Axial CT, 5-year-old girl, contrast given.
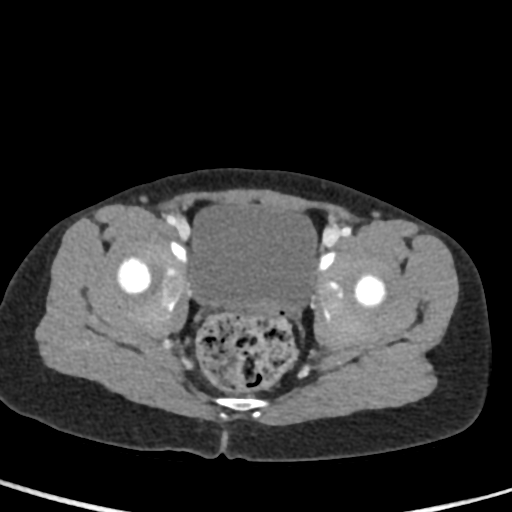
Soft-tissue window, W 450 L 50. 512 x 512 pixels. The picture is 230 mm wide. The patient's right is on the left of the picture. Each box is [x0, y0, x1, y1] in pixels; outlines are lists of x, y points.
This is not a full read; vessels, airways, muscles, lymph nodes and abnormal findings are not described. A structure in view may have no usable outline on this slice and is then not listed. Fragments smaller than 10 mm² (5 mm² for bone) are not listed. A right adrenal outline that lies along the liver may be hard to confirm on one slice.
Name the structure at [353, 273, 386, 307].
Head of the left femur.
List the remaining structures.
- Bladder: outline 220,205 289,210 307,216 316,233 316,258 311,291 304,304 264,303 233,308 208,301 194,290 190,278 193,221 200,211
- Rectum: outline 224,310 279,315 289,321 299,355 269,388 248,395 231,395 214,386 199,369 194,355 196,330 208,315
- Head of the right femur: [117, 258, 151, 294]
- Remaining bones: [167, 301, 174, 310]; [168, 269, 174, 274]; [171, 242, 185, 261]; [217, 398, 265, 409]; [254, 412, 259, 416]; [320, 252, 334, 269]; [325, 311, 329, 318]; [330, 282, 337, 289]
- Body surface (skin): outline 208,168 286,170 338,182 404,210 459,244 473,262 481,280 491,336 489,390 475,419 454,435 397,451 343,459 268,463 116,447 64,433 1,405 1,289 36,242 64,218 118,192 165,176